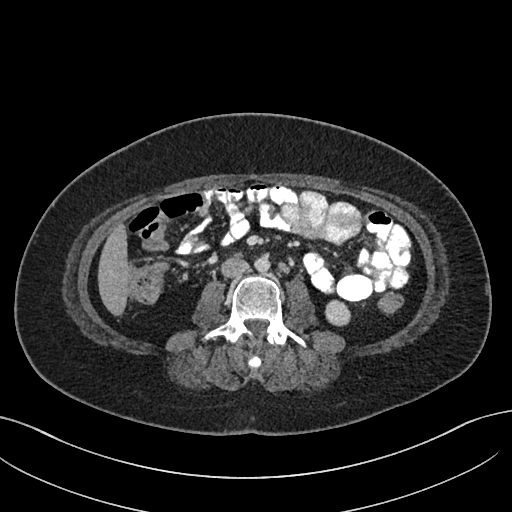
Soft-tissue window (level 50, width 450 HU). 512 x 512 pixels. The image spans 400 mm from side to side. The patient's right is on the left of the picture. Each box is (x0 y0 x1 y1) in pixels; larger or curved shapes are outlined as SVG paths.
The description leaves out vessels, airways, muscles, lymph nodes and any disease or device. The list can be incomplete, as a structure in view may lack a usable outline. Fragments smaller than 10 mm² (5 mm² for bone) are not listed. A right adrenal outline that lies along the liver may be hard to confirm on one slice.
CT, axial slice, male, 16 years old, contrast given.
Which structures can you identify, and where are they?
- Liver: (98 224 127 315); area 12.9 cm²
- Small bowel: outline M254 182L286 186L297 194L316 191L329 203L349 202L361 212L373 209L386 212L405 229L411 242L405 286L399 289L391 287L362 300L349 301L337 293H324L312 283L302 262L307 252L321 254L325 267L336 281L348 274L361 273L356 263L358 252L362 247L371 250L376 235L364 226L344 243H333L261 227L259 215L253 212L247 216L250 224L247 233L222 247L219 244L229 228L230 219L223 204L214 201L209 208L212 219L199 234L210 247L201 253L177 255L173 252L182 238L200 223V216L195 212L165 225L164 236L169 246L162 252L142 249L140 237L127 229L128 223L141 210L164 198L222 186H248Z; area 88.5 cm²
- Large bowel: (127 262 169 305); (377 291 404 313); area 11.4 cm²
- Left kidney: (325 301 350 326); area 3.2 cm²
- Bone: outline M249 277L265 278L277 286L282 323L300 338L304 345L290 335L286 336L282 344L270 343L267 338V328L270 323L265 318L257 317L247 318L243 321L250 333L243 332L235 341L227 339L223 334L206 337L211 331L223 326L229 320L232 310V295L239 283Z; (249 357 260 366)
- Body surface (skin): outline M239 112L298 116L370 136L416 160L451 191L473 225L483 251L491 290L487 336L475 360L456 379L416 401L337 429L305 435H193L141 425L87 407L53 387L36 372L18 338L14 296L24 251L52 201L87 168L149 134L188 120Z